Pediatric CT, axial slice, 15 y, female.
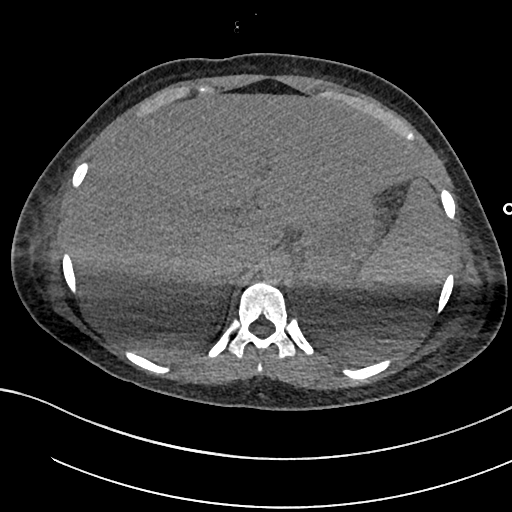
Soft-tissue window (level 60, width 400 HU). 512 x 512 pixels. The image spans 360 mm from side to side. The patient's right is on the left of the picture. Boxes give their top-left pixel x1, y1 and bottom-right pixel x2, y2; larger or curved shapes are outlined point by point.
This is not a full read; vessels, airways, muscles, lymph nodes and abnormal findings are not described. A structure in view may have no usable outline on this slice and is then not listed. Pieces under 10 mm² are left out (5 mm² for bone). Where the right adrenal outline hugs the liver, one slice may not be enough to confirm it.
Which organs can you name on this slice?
Liver, right adrenal, vertebral canal, spleen and stomach.
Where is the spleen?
Outline [417, 176, 424, 177, 432, 187, 449, 229, 447, 266, 427, 332, 413, 351, 403, 358, 361, 365, 340, 361, 324, 352, 308, 335, 290, 303, 287, 288, 326, 286, 353, 274, 391, 229, 408, 187]; area 79.1 cm².
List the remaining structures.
- Liver: outline [234, 94, 315, 97, 347, 106, 385, 126, 419, 150, 435, 168, 442, 189, 436, 189, 423, 174, 413, 175, 369, 199, 347, 205, 300, 227, 239, 275, 228, 290, 213, 323, 215, 330, 207, 338, 201, 353, 190, 362, 159, 362, 119, 349, 85, 319, 67, 251, 70, 212, 89, 164, 112, 138, 151, 114, 187, 100]; area 280.3 cm²
- Right adrenal: x1=216 y1=304 x2=227 y2=326
- Vertebral canal: x1=249 y1=319 x2=274 y2=339
- Stomach: outline [361, 203, 370, 203, 375, 212, 375, 238, 367, 258, 353, 272, 338, 281, 328, 284, 298, 284, 290, 261, 290, 250, 297, 233, 306, 226]; area 25.5 cm²
- Bone: x1=63 y1=255 x2=75 y2=290; outline [84, 163, 87, 165, 86, 173, 81, 182, 76, 186, 74, 185, 72, 180, 74, 173, 77, 168]; outline [127, 353, 135, 354, 157, 366, 167, 368, 167, 371, 159, 373, 139, 366, 128, 358]; outline [175, 88, 186, 88, 187, 92, 184, 95, 153, 107, 142, 117, 139, 117, 136, 114, 140, 106, 147, 100, 153, 99, 159, 94]; x1=200 y1=86 x2=212 y2=93; outline [258, 283, 271, 286, 280, 292, 286, 314, 285, 325, 287, 326, 292, 320, 296, 321, 299, 330, 313, 351, 310, 354, 306, 353, 295, 342, 285, 326, 283, 332, 294, 350, 291, 355, 280, 357, 280, 349, 274, 341, 263, 348, 257, 347, 249, 340, 243, 346, 239, 357, 233, 352, 230, 345, 239, 334, 242, 326, 240, 323, 228, 334, 225, 347, 217, 355, 213, 357, 209, 355, 210, 350, 234, 321, 240, 321, 240, 303, 244, 292] with a hole [263, 307, 264, 313, 274, 323, 276, 330, 269, 337, 261, 340, 250, 333, 247, 327]; x1=258 y1=365 x2=261 y2=370; outline [330, 90, 338, 91, 341, 94, 358, 98, 373, 108, 381, 111, 400, 125, 407, 132, 409, 132, 413, 137, 412, 139, 405, 141, 401, 139, 397, 133, 391, 129, 388, 129, 379, 119, 373, 118, 366, 113, 362, 113, 358, 109, 343, 100, 332, 99, 322, 95, 324, 92]; outline [384, 361, 388, 361, 388, 364, 383, 370, 363, 379, 352, 378, 344, 372, 344, 370, 354, 371]; outline [450, 275, 453, 279, 451, 292, 449, 294, 447, 301, 439, 311, 439, 300, 442, 289, 446, 279]; x1=441 y1=190 x2=455 y2=217
- Body surface (skin): outline [255, 52, 321, 58, 376, 74, 410, 96, 441, 131, 473, 185, 499, 247, 510, 286, 509, 299, 497, 332, 468, 363, 416, 391, 361, 405, 315, 411, 218, 407, 155, 393, 117, 379, 45, 331, 28, 312, 12, 277, 10, 254, 14, 232, 34, 185, 68, 139, 121, 86, 159, 64, 182, 58, 227, 58]